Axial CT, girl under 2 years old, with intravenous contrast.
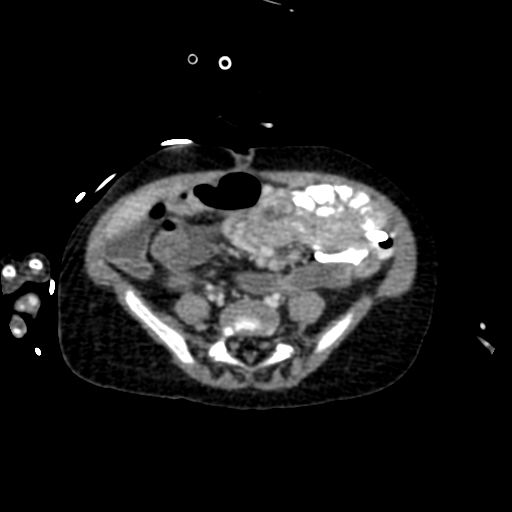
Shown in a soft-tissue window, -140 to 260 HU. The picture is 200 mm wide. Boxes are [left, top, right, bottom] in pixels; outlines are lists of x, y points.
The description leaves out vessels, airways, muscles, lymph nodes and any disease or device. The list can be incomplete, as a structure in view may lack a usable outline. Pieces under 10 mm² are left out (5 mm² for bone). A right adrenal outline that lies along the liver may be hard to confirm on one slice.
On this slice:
Liver at outline 159,187 168,187 169,190 120,231 111,237 105,236 104,234 108,220 113,211 118,206 138,193. Small intestine at [114, 260, 153, 280]; outline 265,182 273,185 344,184 367,192 383,208 395,230 394,254 385,259 364,259 357,265 346,261 308,260 281,270 259,268 224,236 220,227 226,214 254,206 262,195. Large intestine: outline 230,172 256,176 262,184 262,191 254,205 228,211 222,216 217,234 207,244 210,257 206,261 171,271 148,253 144,260 113,263 102,256 101,248 106,240 124,230 167,194; outline 366,260 377,260 380,263 379,271 367,279 353,277 351,283 338,287 301,288 248,294 240,290 233,279 233,274 241,269 280,274 309,263 346,263 356,267. Right kidney at [166, 271, 195, 290]. The bones are at [3, 266, 14, 276]; [30, 260, 41, 269]; outline 128,291 132,292 141,304 153,316 176,332 183,339 186,350 192,360 191,362 183,361 168,344 130,307 126,301 126,294; [209, 341, 237, 363]; [224, 327, 233, 335]; [235, 319, 257, 329]; [266, 344, 292, 363]; outline 348,315 350,315 350,321 343,331 329,345 318,350 318,345 322,337. Skin surface: outline 185,140 236,149 275,144 334,148 371,165 411,198 433,234 438,255 438,280 427,333 417,356 401,377 383,389 351,399 281,409 223,408 127,393 91,383 67,364 54,321 46,309 26,321 17,320 1,292 1,255 56,254 114,179 156,149.